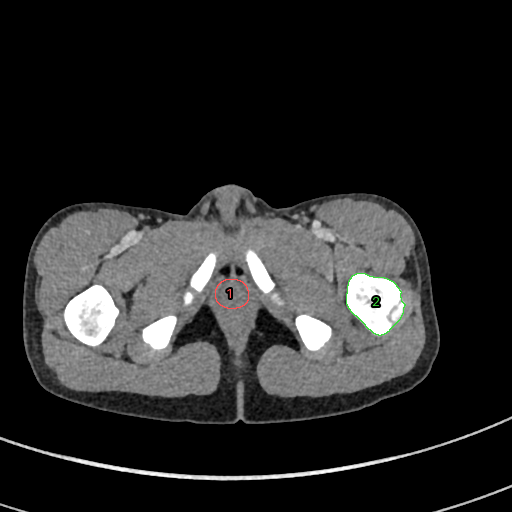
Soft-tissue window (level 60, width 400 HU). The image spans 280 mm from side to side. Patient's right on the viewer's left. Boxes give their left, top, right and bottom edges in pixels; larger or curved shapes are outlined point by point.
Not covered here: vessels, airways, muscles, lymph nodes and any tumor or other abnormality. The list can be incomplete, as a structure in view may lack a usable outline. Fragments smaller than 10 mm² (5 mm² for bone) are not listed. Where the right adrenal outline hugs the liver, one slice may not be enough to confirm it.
CT, axial slice, boy aged 8, with contrast.
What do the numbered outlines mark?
1: prostate
2: left proximal femur
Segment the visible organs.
- Prostate: left=215, top=279, right=248, bottom=308
- Right proximal femur: left=64, top=285, right=119, bottom=346
- Left proximal femur: outline (356, 273) (387, 278) (393, 281) (401, 291) (401, 300) (405, 304) (403, 313) (400, 319) (384, 334) (373, 333) (350, 311) (346, 304) (348, 281)
- Other bones: left=142, top=316, right=175, bottom=349; left=185, top=294, right=191, bottom=302; outline (211, 254) (215, 257) (215, 264) (213, 270) (204, 286) (200, 290) (197, 290) (191, 285) (192, 277) (205, 259); outline (250, 251) (253, 252) (260, 260) (273, 283) (272, 288) (267, 292) (264, 292) (258, 286) (252, 276) (246, 259) (246, 256); left=296, top=315, right=331, bottom=349
- Skin surface: outline (228, 185) (244, 188) (266, 202) (282, 207) (333, 194) (374, 194) (394, 202) (409, 215) (421, 235) (427, 254) (439, 328) (435, 360) (416, 387) (370, 407) (324, 419) (273, 425) (198, 425) (99, 411) (57, 397) (37, 381) (24, 348) (22, 294) (28, 255) (44, 223) (59, 210) (84, 202) (113, 202) (170, 213) (182, 212) (211, 190)